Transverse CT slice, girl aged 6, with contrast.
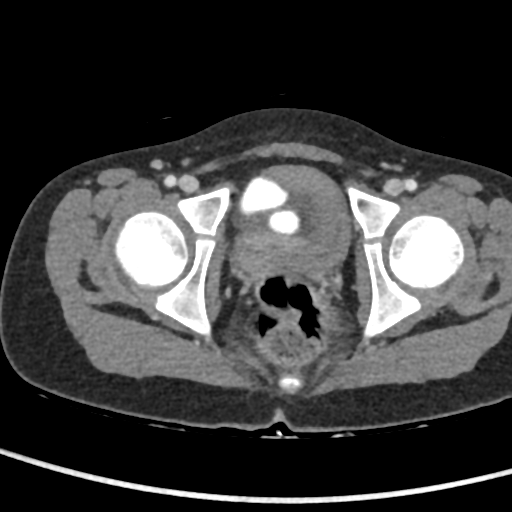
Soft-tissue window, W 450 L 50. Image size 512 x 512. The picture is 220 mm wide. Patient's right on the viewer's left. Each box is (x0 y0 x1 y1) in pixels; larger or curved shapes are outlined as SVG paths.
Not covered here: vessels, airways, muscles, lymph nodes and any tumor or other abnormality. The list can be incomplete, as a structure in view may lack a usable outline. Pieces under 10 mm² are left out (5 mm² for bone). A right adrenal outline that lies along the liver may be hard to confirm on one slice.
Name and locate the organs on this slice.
Right femoral head: outline M148 213L159 214L171 220L180 231L186 247V258L182 269L172 279L159 284H143L133 280L116 250V241L124 225L135 216Z. Urinary bladder: outline M278 165H299L318 170L341 191L349 217V240L344 256L337 263L322 268L276 267L255 271L246 270L237 263L235 241L243 234L302 237L312 229L313 215L305 200L261 172Z. Small intestine: (239 176 288 216); (267 210 299 234). Rectum at outline M272 273H288L301 278L337 316L338 333L332 344L316 359L301 367L283 368L268 363L245 331L248 316L258 306L256 284Z. Uterus and cervix: (250 271 269 280). Left femoral head: outline M417 216L439 218L455 231L461 242L463 251L461 263L451 276L436 285L425 287L410 285L401 280L390 265L389 252L392 239L406 222Z. Other bones: outline M198 239H209L214 242L205 271L203 288L205 313L209 324V332L206 334L192 329L156 308L158 296L169 291L190 272L194 264L196 241Z; (178 188 229 235); (282 377 297 388); outline M349 188H354L371 196L392 202L399 207L398 212L387 225L382 235L371 238H366L364 236V231L355 218L352 210L348 193Z; outline M377 242L381 245L382 261L387 275L403 291L413 296L419 302L420 307L381 332L366 335L365 330L372 305V284L364 245Z. Skin surface: outline M275 107L330 112L409 146L510 173V401L422 424L350 435L282 429H173L48 393L26 381L1 356V263L25 211L48 182L65 170L100 156L166 142L240 113Z.